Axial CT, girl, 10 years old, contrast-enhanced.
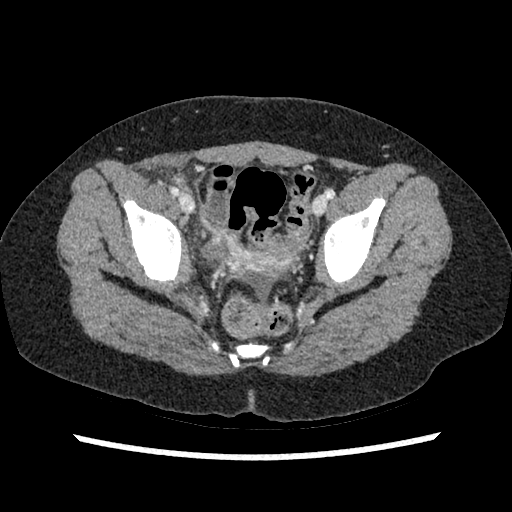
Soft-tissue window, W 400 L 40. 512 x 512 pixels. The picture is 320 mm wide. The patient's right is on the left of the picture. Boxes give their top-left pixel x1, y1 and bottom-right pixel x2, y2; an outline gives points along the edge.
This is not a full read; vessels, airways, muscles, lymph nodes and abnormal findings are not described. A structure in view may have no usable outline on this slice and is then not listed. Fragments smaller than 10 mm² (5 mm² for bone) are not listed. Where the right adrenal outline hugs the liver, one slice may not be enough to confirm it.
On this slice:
Gonad (ovary): x1=199 y1=241 x2=228 y2=259; 1.7 cm²
Small intestine: x1=200 y1=163 x2=234 y2=232; 6.3 cm²
Large intestine: outline [247, 165, 275, 170, 287, 181, 295, 170, 310, 172, 317, 177, 309, 196, 309, 239, 304, 248, 286, 263, 280, 263, 258, 249, 228, 246, 219, 239, 210, 239, 211, 233, 220, 235, 226, 231, 230, 185, 235, 173]; 27.3 cm²
Rectum: outline [236, 292, 240, 292, 248, 299, 259, 304, 272, 301, 288, 303, 294, 316, 291, 329, 278, 337, 256, 336, 242, 340, 231, 336, 222, 326, 220, 316, 225, 301]; 10.3 cm²
Uterus and cervix: outline [232, 246, 235, 246, 245, 251, 259, 252, 266, 256, 270, 256, 276, 261, 276, 264, 273, 268, 264, 271, 249, 270, 230, 255, 229, 250]; 2.9 cm²
Bones: outline [128, 200, 133, 200, 142, 209, 164, 217, 178, 231, 181, 248, 180, 261, 173, 279, 160, 281, 152, 279, 146, 274, 132, 243, 131, 229, 123, 205]; x1=230 y1=354 x2=239 y2=366; x1=237 y1=344 x2=266 y2=357; x1=282 y1=343 x2=293 y2=354; outline [375, 198, 382, 198, 385, 204, 377, 219, 367, 256, 354, 275, 347, 280, 337, 282, 330, 276, 325, 265, 325, 235, 329, 228, 340, 218, 364, 210]
Skin surface: outline [212, 95, 290, 96, 326, 101, 380, 120, 428, 149, 473, 190, 510, 240, 510, 297, 497, 330, 481, 343, 444, 360, 416, 391, 403, 399, 354, 415, 298, 423, 278, 423, 252, 414, 194, 416, 171, 413, 82, 387, 27, 360, 16, 343, 1, 297, 1, 230, 48, 175, 102, 130, 162, 104]